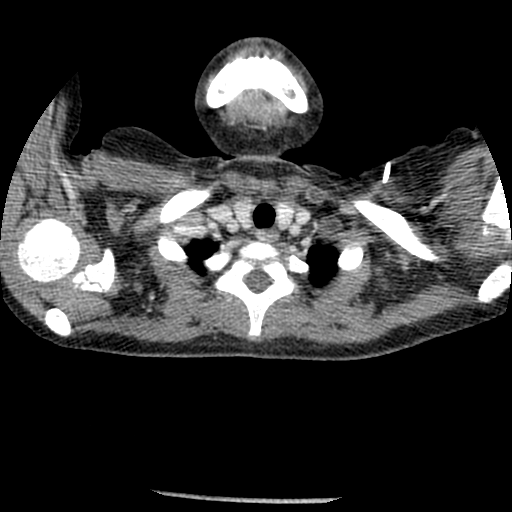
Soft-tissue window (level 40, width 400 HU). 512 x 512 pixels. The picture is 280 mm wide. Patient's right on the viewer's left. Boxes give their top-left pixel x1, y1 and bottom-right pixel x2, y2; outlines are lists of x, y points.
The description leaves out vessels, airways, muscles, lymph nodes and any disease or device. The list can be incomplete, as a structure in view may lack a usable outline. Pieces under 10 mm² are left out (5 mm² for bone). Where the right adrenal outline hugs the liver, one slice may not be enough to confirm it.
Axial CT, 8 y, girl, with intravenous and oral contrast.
On this slice:
- Spinal canal: x1=244 y1=271 x2=270 y2=292
- Right lung: outline [196, 241, 210, 242, 215, 245, 214, 251, 200, 260, 201, 270, 198, 270, 194, 267, 190, 262, 190, 257, 187, 253, 188, 248]
- Left lung: x1=308 y1=246 x2=336 y2=283
- Esophagus: x1=254 y1=229 x2=278 y2=243
- Skeleton: outline [50, 219, 62, 222, 71, 229, 71, 234, 79, 244, 79, 254, 70, 271, 59, 278, 43, 281, 34, 279, 24, 270, 18, 252, 20, 244, 26, 238, 26, 234, 43, 220]; x1=45 y1=308 x2=70 y2=335; outline [107, 250, 111, 253, 113, 258, 114, 276, 111, 285, 106, 290, 104, 290, 103, 288, 101, 291, 83, 289, 80, 287, 83, 283, 82, 281, 77, 284, 72, 280, 79, 272, 83, 272, 86, 266, 89, 264, 95, 265, 99, 263, 103, 259, 104, 254]; x1=158 y1=237 x2=185 y2=260; outline [193, 190, 204, 191, 207, 194, 201, 203, 191, 208, 183, 215, 174, 217, 169, 221, 164, 221, 161, 219, 161, 209, 170, 199, 182, 192]; outline [237, 57, 242, 59, 266, 57, 285, 66, 303, 90, 306, 109, 302, 112, 292, 111, 278, 98, 259, 87, 256, 90, 246, 88, 229, 102, 217, 107, 211, 106, 206, 97, 211, 81]; x1=206 y1=253 x2=229 y2=269; outline [240, 260, 247, 262, 252, 267, 242, 276, 242, 281, 254, 294, 263, 292, 275, 282, 264, 269, 264, 266, 275, 262, 283, 266, 287, 278, 293, 286, 290, 293, 276, 299, 268, 306, 264, 312, 258, 335, 250, 335, 249, 333, 250, 317, 245, 303, 236, 295, 225, 292, 216, 286, 218, 280]; x1=241 y1=242 x2=277 y2=259; x1=289 y1=255 x2=307 y2=272; x1=339 y1=247 x2=362 y2=269; outline [362, 200, 367, 200, 375, 206, 386, 208, 399, 214, 405, 220, 416, 240, 434, 257, 432, 259, 425, 259, 417, 256, 392, 239, 359, 210, 357, 203]; outline [502, 265, 507, 265, 510, 268, 510, 271, 508, 273, 508, 286, 505, 287, 498, 295, 492, 297, 489, 300, 481, 300, 479, 298, 479, 290, 482, 284, 497, 268]; outline [498, 181, 500, 182, 500, 188, 502, 190, 502, 196, 504, 198, 504, 206, 506, 208, 506, 218, 508, 220, 508, 227, 506, 228, 501, 228, 495, 224, 487, 223, 482, 217, 486, 210, 486, 207, 488, 205, 496, 183]
- Outer skin contour: outline [249, 37, 269, 38, 289, 49, 307, 69, 319, 90, 322, 100, 319, 126, 297, 154, 305, 162, 345, 174, 356, 174, 412, 148, 437, 142, 455, 130, 468, 129, 479, 135, 491, 156, 510, 208, 510, 299, 496, 316, 399, 351, 354, 360, 119, 355, 57, 345, 33, 332, 16, 317, 1, 297, 1, 210, 22, 151, 55, 97, 67, 86, 73, 85, 78, 89, 81, 116, 76, 143, 81, 149, 92, 148, 116, 128, 137, 127, 159, 136, 183, 152, 200, 155, 210, 147, 195, 108, 200, 76, 220, 50]